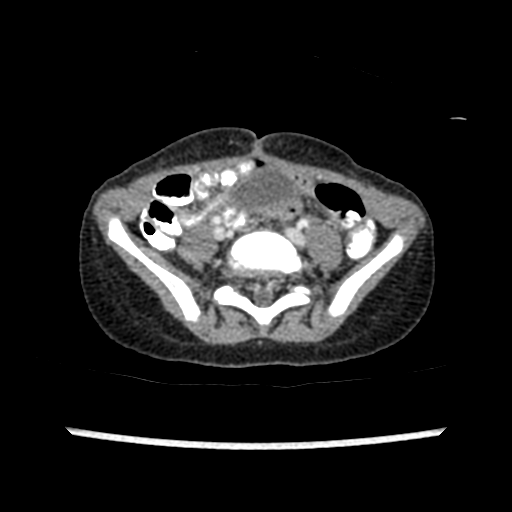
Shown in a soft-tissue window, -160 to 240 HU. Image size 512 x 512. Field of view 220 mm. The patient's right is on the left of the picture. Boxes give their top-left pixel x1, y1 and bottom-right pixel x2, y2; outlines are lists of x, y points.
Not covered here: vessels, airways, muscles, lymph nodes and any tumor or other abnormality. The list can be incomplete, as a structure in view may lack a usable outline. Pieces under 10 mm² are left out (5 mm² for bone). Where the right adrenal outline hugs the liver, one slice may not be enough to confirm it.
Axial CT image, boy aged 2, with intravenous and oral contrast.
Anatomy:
| Label | Position |
|---|---|
| Large bowel | outline [142, 209, 145, 209, 147, 218, 154, 226, 163, 234, 169, 236, 174, 240, 175, 244, 171, 249, 166, 251, 158, 251, 143, 236, 140, 230, 139, 222]; outline [286, 170, 317, 179, 338, 179, 356, 187, 367, 205, 375, 226, 375, 242, 372, 250, 360, 259, 352, 259, 346, 252, 341, 228, 317, 200] |
| Small bowel | outline [252, 155, 267, 158, 273, 163, 253, 171, 229, 188, 223, 200, 245, 210, 299, 196, 303, 208, 296, 217, 287, 220, 267, 217, 252, 227, 232, 228, 223, 223, 220, 213, 215, 212, 180, 237, 165, 233, 149, 218, 147, 205, 154, 183, 162, 176, 173, 172, 218, 168] |
| Bladder | outline [273, 167, 281, 170, 294, 183, 298, 190, 298, 193, 295, 196, 255, 207, 239, 207, 225, 199, 225, 195, 233, 187, 254, 173] |
| Bone | outline [113, 218, 119, 220, 130, 240, 145, 256, 179, 278, 187, 286, 199, 310, 196, 320, 186, 319, 178, 302, 167, 286, 144, 263, 109, 237, 109, 223]; outline [223, 286, 229, 286, 240, 296, 246, 298, 253, 305, 259, 308, 271, 306, 280, 298, 291, 293, 298, 286, 308, 290, 309, 292, 305, 295, 309, 301, 303, 304, 289, 306, 277, 313, 268, 323, 261, 324, 244, 309, 236, 305, 219, 303, 215, 299, 214, 293]; outline [259, 231, 276, 233, 288, 240, 295, 249, 301, 264, 300, 267, 295, 271, 287, 273, 279, 269, 250, 268, 242, 265, 234, 267, 231, 262, 233, 263, 236, 260, 233, 258, 231, 250, 235, 242, 247, 234]; outline [396, 235, 402, 239, 402, 247, 400, 251, 384, 262, 362, 283, 342, 313, 335, 316, 332, 315, 329, 311, 329, 308, 341, 285, 381, 252] |
| Body surface (skin) | outline [217, 127, 236, 127, 261, 133, 293, 132, 318, 138, 398, 182, 418, 198, 428, 214, 433, 232, 434, 282, 425, 312, 405, 336, 375, 353, 333, 364, 216, 368, 142, 355, 116, 343, 101, 330, 87, 306, 79, 274, 80, 229, 90, 199, 102, 184, 135, 162, 189, 134] |